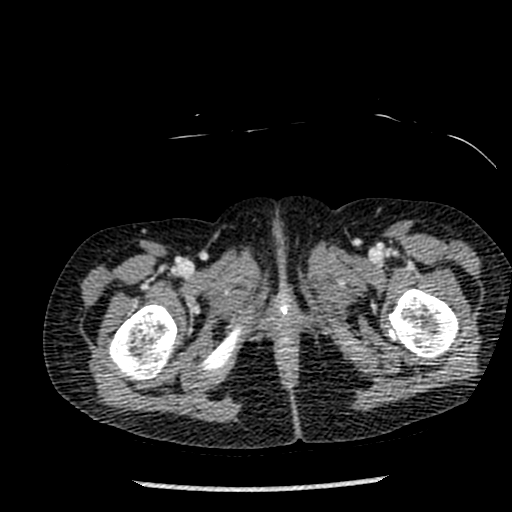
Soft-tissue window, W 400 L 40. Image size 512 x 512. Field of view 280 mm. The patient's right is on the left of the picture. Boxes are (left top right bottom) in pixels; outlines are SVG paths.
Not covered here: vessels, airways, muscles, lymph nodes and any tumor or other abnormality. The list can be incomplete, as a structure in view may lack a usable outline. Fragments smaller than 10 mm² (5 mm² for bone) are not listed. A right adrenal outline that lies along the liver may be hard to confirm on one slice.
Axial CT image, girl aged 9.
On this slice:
Upper right femur at outline M150 305H158L168 313L175 325L176 332L171 353L160 370L150 378H138L127 374L118 367L111 356L110 349L118 329L137 312Z. Upper left femur: outline M411 289L436 298L446 305L455 316L457 323L455 335L449 346L437 355H419L399 339L390 336L389 331L393 327L389 316L395 310L402 295Z. Remaining bones: outline M238 329L239 331L233 344L234 346L228 353L229 355L223 364L219 367L205 369L207 365L204 363L205 360L232 332Z. The body surface (skin) is at outline M291 195L309 196L333 205L364 198L445 204L473 219L510 259V299L487 364L463 402L435 417L370 439L258 450H224L167 443L105 425L85 415L57 391L44 360V318L61 271L86 239L121 224L168 218L209 219L241 200Z.